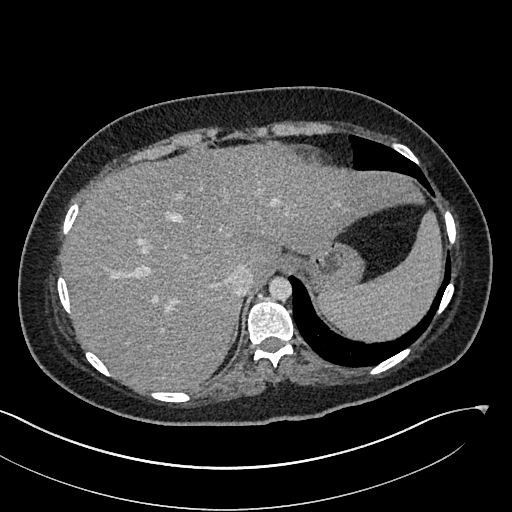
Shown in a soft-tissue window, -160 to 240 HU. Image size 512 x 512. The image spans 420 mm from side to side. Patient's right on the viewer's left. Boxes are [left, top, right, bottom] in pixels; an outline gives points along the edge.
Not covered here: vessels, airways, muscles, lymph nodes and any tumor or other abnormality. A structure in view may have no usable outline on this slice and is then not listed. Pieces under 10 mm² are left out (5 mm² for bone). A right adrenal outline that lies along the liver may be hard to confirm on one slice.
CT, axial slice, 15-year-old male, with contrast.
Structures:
Liver: outline 268,141 281,144 319,164 406,176 415,182 424,201 394,205 364,215 311,255 284,247 263,275 258,276 245,265 232,267 227,275 227,284 238,299 235,328 224,356 199,385 180,391 152,391 122,381 82,343 71,314 62,255 86,198 101,180 135,164 164,161 205,147 221,148. The right adrenal gland is at outline 238,316 238,326 237,327 237,332 236,333 235,338 232,344 232,341 233,340 234,333 235,332 236,326 237,325 237,322 238,321; [239, 300, 242, 312]. The spinal canal is at outline 270,336 274,336 282,341 282,345 273,351 266,350 260,346 262,341. The esophagus is at outline 286,256 297,257 299,260 299,264 296,267 288,267 284,265 281,262 281,259. Left lung: outline 446,277 447,281 432,317 416,339 400,351 371,365 343,365 325,359 304,338 294,318 292,278 303,285 315,315 334,334 362,344 394,342 415,328 428,315; outline 352,136 370,140 386,146 410,160 421,171 428,186 424,186 416,177 399,171 391,171 389,169 357,169 354,166 354,149 350,140. The stomach is at outline 332,241 344,242 351,246 363,259 364,272 360,281 349,287 316,291 308,276 306,265 311,256. The spleen is at outline 429,209 434,211 439,225 442,266 437,291 419,321 394,339 371,343 358,341 331,324 318,307 317,295 364,284 401,264 414,246 422,219. Bones at outline 60,278 63,279 66,285 69,300 69,311 65,309 60,300 58,292 58,280; outline 73,205 77,206 78,212 71,227 66,232 64,232 64,222 66,215; outline 88,352 92,353 104,365 109,375 102,373 90,363 86,357 86,354; outline 156,392 180,392 185,394 188,397 188,399 179,402 164,401 157,399 152,395; outline 264,302 278,304 287,312 293,329 292,335 288,340 283,340 275,335 269,335 259,343 254,344 250,339 250,331 248,328 248,318 250,312 255,305; outline 287,344 291,346 292,352 290,354 285,353 280,356 275,366 268,357 260,357 256,360 254,359 254,353 257,349 260,349 265,352 274,353; outline 404,350 409,351 406,356 397,363 377,373 371,372 382,362; outline 395,145 401,145 406,147 412,153 417,162 399,151 396,151 394,147; outline 450,284 453,287 451,297 444,308 441,311 439,311 444,292 448,285; outline 447,212 453,219 455,227 455,237 452,242 450,240 446,228 445,215. Skin surface at outline 281,86 340,88 374,98 422,128 457,168 483,213 491,242 493,269 485,312 467,350 448,367 376,399 319,417 261,425 148,423 97,407 64,389 40,368 32,356 18,309 18,274 24,243 36,211 60,170 91,136 135,110 190,96.